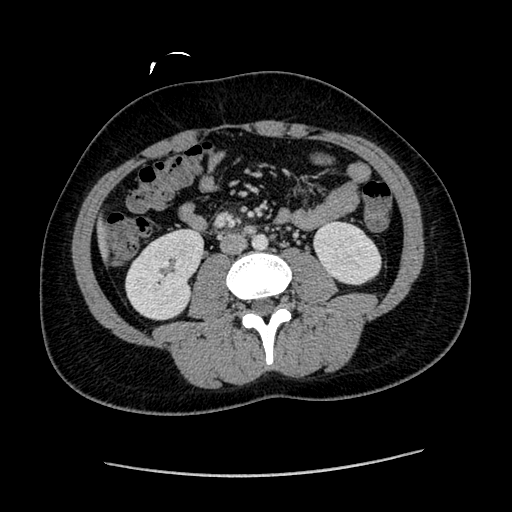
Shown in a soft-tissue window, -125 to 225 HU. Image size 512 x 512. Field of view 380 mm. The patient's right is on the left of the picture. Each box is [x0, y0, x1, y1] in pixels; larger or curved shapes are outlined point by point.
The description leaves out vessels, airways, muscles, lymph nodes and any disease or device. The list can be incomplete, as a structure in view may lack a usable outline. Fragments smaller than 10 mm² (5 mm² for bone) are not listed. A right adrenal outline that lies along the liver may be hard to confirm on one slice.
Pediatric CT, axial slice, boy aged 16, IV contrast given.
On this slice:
The liver is at outline 102,211 102,224 109,251 107,264 105,264 102,260 96,239 96,217. Large intestine at [106, 210, 152, 262]; [361, 179, 391, 232]. Small intestine at outline 200,140 211,141 216,150 223,150 215,165 217,187 214,192 201,191 200,180 203,175 200,173 192,184 177,189 164,208 150,208 144,212 132,211 128,208 125,199 136,188 138,172 143,165 180,154; outline 187,201 191,201 194,203 193,211 205,220 207,225 205,229 197,229 187,225 178,218 177,211 179,206; outline 314,152 343,160 366,162 369,165 370,174 355,184 358,195 357,203 351,212 332,218 310,229 302,230 290,222 279,224 277,217 281,208 313,209 320,205 331,192 347,179 347,176 337,167 313,161 311,155. The right kidney is at outline 181,229 198,232 203,241 202,256 187,278 190,286 189,297 183,308 172,317 160,320 144,316 136,310 126,292 125,284 130,268 150,243 164,234. Left kidney at outline 333,222 356,227 375,245 380,257 380,264 376,273 370,279 361,283 344,282 333,277 322,264 314,248 314,238 321,227. Skeleton at [227, 253, 291, 299]; outline 279,309 286,309 290,314 290,318 286,321 279,323 275,330 273,340 273,357 272,362 269,364 266,361 266,352 263,346 262,337 260,333 254,327 247,328 243,324 242,318 246,314 252,313 259,316 267,325 272,315. Outer skin contour: outline 267,70 315,78 349,94 406,140 437,174 457,213 469,260 469,305 458,337 439,360 418,375 381,391 346,399 313,401 272,397 209,413 150,415 115,409 82,396 54,369 46,352 40,321 40,262 44,236 56,202 77,162 100,129 118,111 148,92 183,82.